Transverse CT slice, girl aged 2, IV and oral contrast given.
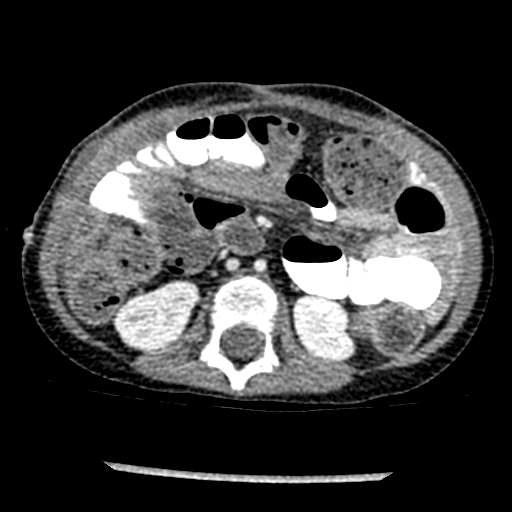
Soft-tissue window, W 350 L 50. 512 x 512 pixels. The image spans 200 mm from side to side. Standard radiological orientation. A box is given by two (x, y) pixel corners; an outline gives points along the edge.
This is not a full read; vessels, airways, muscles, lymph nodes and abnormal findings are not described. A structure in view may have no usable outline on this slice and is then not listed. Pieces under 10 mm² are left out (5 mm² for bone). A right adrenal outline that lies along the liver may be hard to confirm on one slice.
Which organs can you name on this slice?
Large intestine, small intestine, right kidney and left kidney.
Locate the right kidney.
Outline (173, 281) (189, 282) (197, 290) (197, 297) (181, 333) (160, 348) (146, 350) (129, 346) (114, 325) (117, 311) (129, 299).
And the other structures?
- Large intestine: outline (84, 206) (130, 220) (144, 228) (153, 237) (160, 255) (159, 271) (131, 286) (111, 312) (109, 320) (98, 326) (88, 325) (72, 313) (56, 263) (60, 239) (69, 222); (246, 112)-(306, 171); outline (344, 132) (361, 132) (379, 138) (407, 160) (409, 175) (386, 209) (379, 212) (356, 209) (345, 203) (326, 181) (320, 163) (320, 147) (328, 136); outline (393, 302) (402, 302) (412, 307) (420, 313) (424, 321) (424, 331) (419, 342) (410, 351) (399, 357) (390, 357) (373, 346) (357, 325) (357, 320) (363, 313) (376, 306)
- Small intestine: outline (222, 111) (242, 116) (247, 137) (274, 171) (281, 175) (303, 169) (313, 173) (335, 201) (350, 212) (368, 217) (384, 216) (397, 202) (414, 169) (427, 176) (451, 206) (463, 242) (459, 286) (438, 323) (430, 325) (420, 308) (402, 299) (359, 304) (349, 297) (309, 292) (298, 286) (284, 268) (279, 242) (292, 230) (310, 224) (290, 209) (251, 201) (253, 221) (265, 233) (265, 248) (251, 254) (225, 251) (217, 256) (210, 271) (178, 275) (165, 269) (158, 239) (145, 223) (131, 215) (108, 213) (90, 203) (90, 195) (99, 180) (152, 138) (186, 118)
- Left kidney: outline (312, 295) (337, 302) (346, 310) (345, 331) (354, 344) (354, 352) (346, 359) (336, 361) (315, 358) (304, 349) (294, 326) (293, 305) (298, 298)
- Skeleton: outline (245, 277) (254, 277) (266, 284) (275, 294) (276, 308) (268, 320) (271, 329) (265, 333) (255, 324) (239, 321) (220, 333) (218, 353) (237, 372) (240, 372) (250, 363) (264, 356) (269, 336) (277, 364) (272, 364) (269, 372) (252, 374) (244, 382) (243, 387) (237, 389) (231, 386) (230, 379) (223, 371) (208, 365) (201, 356) (215, 329) (212, 315) (216, 311) (214, 308) (216, 294) (229, 282)
- Outer skin contour: outline (214, 80) (259, 84) (315, 82) (348, 88) (372, 98) (428, 132) (461, 165) (477, 191) (491, 230) (495, 256) (493, 281) (483, 316) (473, 336) (459, 355) (430, 381) (406, 393) (349, 407) (242, 403) (172, 395) (99, 377) (73, 363) (42, 332) (30, 310) (22, 283) (22, 242) (30, 220) (66, 157) (85, 136) (140, 98) (178, 84)